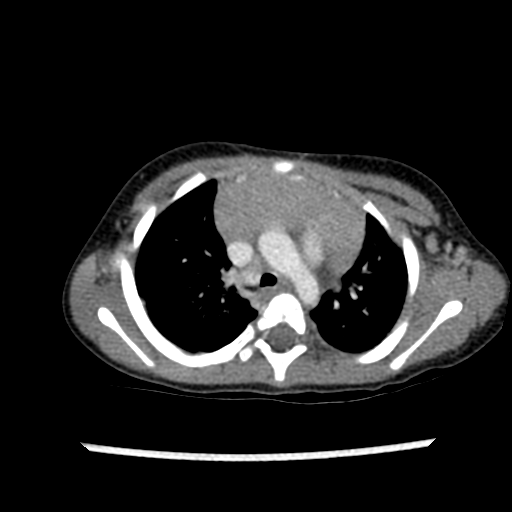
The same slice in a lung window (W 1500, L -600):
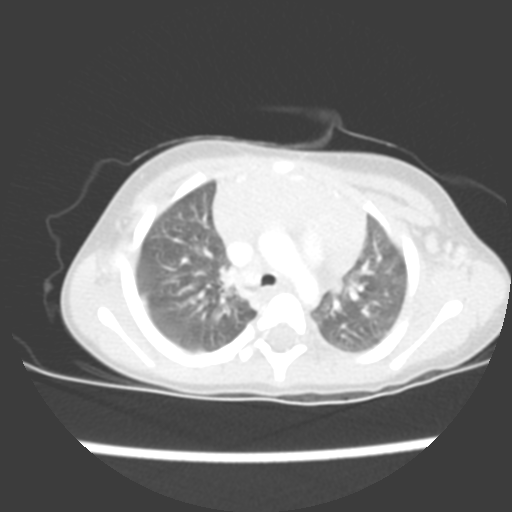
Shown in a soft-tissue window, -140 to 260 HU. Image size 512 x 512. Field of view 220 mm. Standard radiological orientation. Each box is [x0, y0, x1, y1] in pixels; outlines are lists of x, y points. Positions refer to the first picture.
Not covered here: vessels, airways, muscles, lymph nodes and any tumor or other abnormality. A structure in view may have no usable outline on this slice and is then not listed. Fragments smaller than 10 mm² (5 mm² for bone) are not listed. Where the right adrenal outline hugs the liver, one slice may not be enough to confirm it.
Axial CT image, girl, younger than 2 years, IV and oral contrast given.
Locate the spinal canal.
Outline 280,323 288,324 292,328 295,335 293,345 286,351 276,351 271,348 268,343 268,335 270,331 273,327.
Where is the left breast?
Outline 301,155 377,158 403,164 418,171 430,180 451,204 465,228 465,239 460,240 449,234 442,227 440,215 434,205 412,187 395,179 374,173 305,161 300,158.
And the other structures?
- Right lung: outline 211,180 216,185 213,223 229,262 220,270 222,286 227,293 233,291 246,300 256,314 228,343 212,351 191,351 167,338 152,321 146,300 138,291 136,264 142,242 158,216 174,202
- Left lung: outline 369,217 379,224 403,258 405,293 397,317 379,341 365,349 350,351 323,337 312,312 328,292 333,295 331,308 336,311 341,308 336,295 343,292 352,300 358,299 364,286 351,278 345,282 344,278 362,253
- Esophagus: [256, 287, 275, 302]
- Right breast: outline 201,143 220,143 253,148 261,150 262,153 198,157 171,167 151,181 133,201 125,215 119,240 113,242 94,241 94,232 116,198 140,170 170,150
- Skeleton: outline 101,307 106,308 111,313 122,331 153,363 153,365 147,365 115,330 104,324 100,320 98,317 98,310; outline 118,259 125,260 128,264 137,295 152,326 184,356 198,357 203,354 213,353 235,340 249,325 253,329 253,336 241,349 249,348 251,354 243,360 238,351 227,361 201,367 187,366 164,355 144,335 128,307 122,287 122,270 116,264; [132, 206, 155, 247]; outline 198,173 203,174 205,179 174,199 173,198 177,190 185,182; outline 259,339 266,343 269,346 270,350 274,353 285,353 295,346 300,345 304,346 305,350 289,363 285,369 283,379 277,380 275,378 274,369 272,365 268,361 268,359 261,349 255,344; outline 283,293 292,295 300,305 305,324 302,333 298,333 286,321 280,321 275,325 263,329 260,329 258,327 258,321 263,316 264,311 269,303 274,297; [275, 162, 291, 171]; outline 402,323 405,324 405,330 403,335 385,356 376,361 368,363 360,361 362,357 379,345; outline 368,202 370,202 383,216 387,222 387,227 363,207; outline 454,300 457,300 461,303 461,309 455,315 448,317 432,330 421,343 408,355 404,362 398,368 392,368 390,364 412,346 429,329 444,305; outline 404,238 411,242 415,248 418,258 418,280 417,285 412,293 410,290 411,285 409,280 408,267 404,256
- Outer skin contour: outline 206,140 303,152 369,154 396,160 422,172 445,193 473,233 510,272 507,300 510,306 499,328 464,361 371,391 331,395 192,395 117,371 87,349 72,332 62,303 66,279 98,221 137,171 169,150